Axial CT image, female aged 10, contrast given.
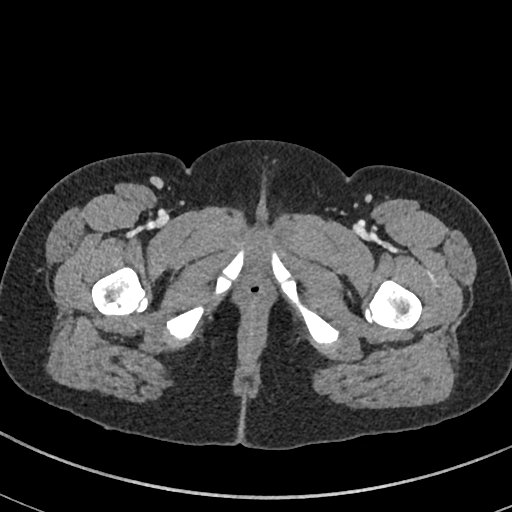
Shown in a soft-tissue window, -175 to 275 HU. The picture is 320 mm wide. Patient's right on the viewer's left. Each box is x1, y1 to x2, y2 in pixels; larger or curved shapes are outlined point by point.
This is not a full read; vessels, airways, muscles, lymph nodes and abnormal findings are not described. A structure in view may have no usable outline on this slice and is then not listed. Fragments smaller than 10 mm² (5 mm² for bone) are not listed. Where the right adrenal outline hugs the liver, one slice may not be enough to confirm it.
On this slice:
| Label | Position |
|---|---|
| Right proximal femur | x1=91 y1=266 x2=147 y2=314 |
| Left proximal femur | x1=365 y1=280 x2=421 y2=328 |
| Other bones | outline [196, 307, 201, 307, 203, 311, 192, 332, 187, 337, 181, 339, 171, 334, 167, 327, 167, 322]; outline [241, 251, 243, 252, 243, 259, 238, 274, 234, 279, 230, 280, 230, 284, 225, 290, 220, 293, 216, 293, 218, 278, 229, 278, 223, 272, 223, 270]; outline [274, 253, 290, 274, 287, 279, 289, 281, 292, 280, 295, 283, 298, 302, 303, 307, 320, 317, 338, 332, 337, 338, 331, 343, 320, 343, 312, 337, 299, 307, 282, 289, 281, 283, 275, 276, 272, 267, 272, 255] |
| Skin surface | outline [240, 140, 276, 140, 297, 144, 348, 172, 372, 165, 404, 168, 439, 180, 462, 194, 486, 219, 510, 263, 509, 377, 475, 408, 434, 425, 402, 433, 284, 450, 240, 445, 183, 445, 118, 433, 50, 407, 22, 391, 0, 362, 0, 278, 1, 269, 23, 224, 43, 196, 71, 172, 105, 158, 158, 152, 190, 161, 217, 146] |